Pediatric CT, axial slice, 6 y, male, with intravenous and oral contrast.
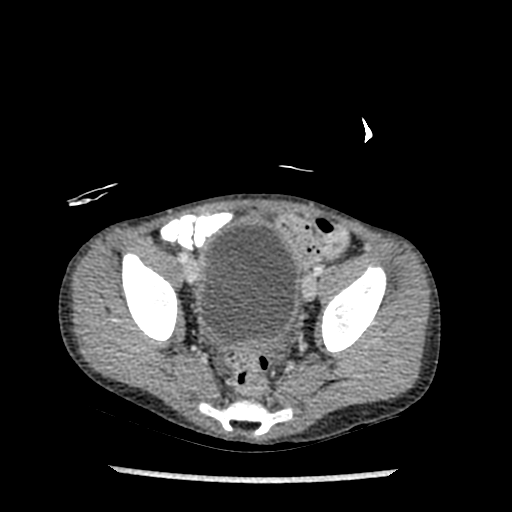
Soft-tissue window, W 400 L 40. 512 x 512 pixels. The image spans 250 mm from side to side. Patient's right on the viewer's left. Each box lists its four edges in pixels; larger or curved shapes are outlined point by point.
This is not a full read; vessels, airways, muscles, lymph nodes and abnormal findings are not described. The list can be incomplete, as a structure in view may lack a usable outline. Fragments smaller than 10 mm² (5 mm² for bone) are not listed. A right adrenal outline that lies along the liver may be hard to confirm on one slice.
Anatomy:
Small intestine: outline (222, 212) (231, 212) (233, 215) (219, 229) (210, 234) (198, 247) (194, 249) (185, 247) (181, 243) (172, 239) (168, 239) (161, 233) (162, 227) (167, 222) (176, 218) (183, 216) (210, 216); about 3.7 cm² on this slice
Large intestine: outline (286, 214) (308, 219) (322, 216) (336, 224) (343, 225) (349, 231) (349, 243) (334, 258) (314, 265) (304, 266) (299, 262) (294, 251) (274, 224) (278, 216); about 6.4 cm² on this slice
Urinary bladder: outline (249, 221) (261, 221) (274, 228) (291, 250) (301, 271) (297, 303) (288, 329) (278, 339) (218, 345) (206, 340) (200, 328) (197, 280) (201, 258) (224, 230); about 25.4 cm² on this slice
Rectum: left=215, top=349, right=282, bottom=394; about 5.6 cm² on this slice
Skeleton: outline (129, 253) (137, 256) (146, 267) (165, 280) (175, 294) (176, 319) (170, 336) (165, 340) (156, 340) (145, 334) (130, 313) (122, 282) (124, 256); outline (202, 403) (207, 404) (219, 411) (225, 411) (230, 407) (234, 407) (238, 403) (242, 403) (246, 407) (254, 405) (259, 408) (263, 408) (269, 414) (274, 414) (289, 408) (291, 410) (291, 417) (272, 424) (269, 429) (262, 434) (257, 434) (255, 432) (262, 424) (260, 421) (257, 420) (232, 418) (228, 421) (231, 429) (227, 430) (218, 419) (206, 414) (200, 409) (199, 407); outline (369, 267) (379, 267) (385, 276) (384, 292) (373, 322) (353, 343) (342, 350) (332, 352) (328, 350) (323, 341) (321, 325) (324, 312) (329, 303)
Outer skin contour: outline (254, 192) (305, 198) (397, 234) (419, 251) (433, 277) (439, 299) (439, 355) (429, 386) (404, 411) (384, 421) (314, 443) (235, 443) (175, 425) (111, 393) (93, 381) (70, 356) (60, 331) (58, 300) (66, 269) (88, 240) (124, 220) (214, 196)